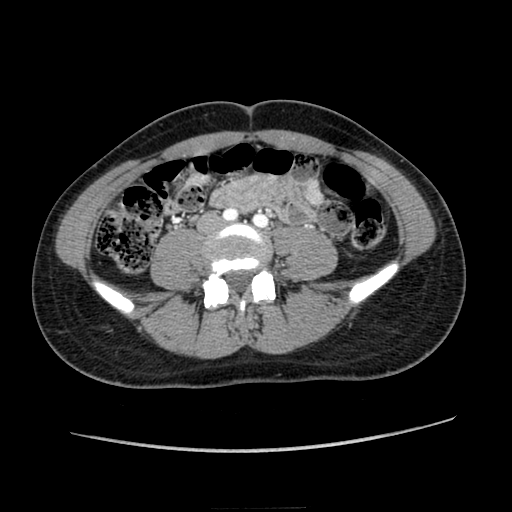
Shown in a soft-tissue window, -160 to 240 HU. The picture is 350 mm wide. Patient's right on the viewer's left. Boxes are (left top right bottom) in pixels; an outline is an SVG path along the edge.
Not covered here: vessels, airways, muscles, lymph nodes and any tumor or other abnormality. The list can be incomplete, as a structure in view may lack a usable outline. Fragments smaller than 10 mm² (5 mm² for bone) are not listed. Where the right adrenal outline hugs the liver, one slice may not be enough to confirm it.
Axial CT image, 15 y, girl, with intravenous contrast.
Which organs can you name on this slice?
Small bowel and large bowel.
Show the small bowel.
Outline M239 142H248L257 148L272 146L315 156L320 163L319 187L343 201L351 210L352 222L348 232L338 235L313 222L285 223L265 205L241 213L236 207L217 208L206 202L197 210L167 215L161 195L139 177L148 168L166 160L212 154Z.
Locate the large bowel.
Outline M132 185H144L153 190L161 198L163 205L162 223L155 239L151 260L138 273L122 271L112 258L102 255L95 247V232L99 221L106 212L118 206L123 189Z; outline M330 161H341L356 169L365 182L367 195L377 198L381 204L385 226L384 234L369 248H359L352 243L353 207L333 193L322 181V171L325 164Z.
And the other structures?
- Bone: outline M96 283L103 284L128 299L133 305L132 309L126 312L113 305L98 291L95 285Z; outline M245 257L254 258L258 261V264L255 267L248 269H230L221 273L218 277L225 281L228 287V297L224 303H218L215 306L211 305L209 307H206L204 304L205 293L203 284L209 279L210 275L215 273L212 269V264L215 261L221 259L234 260L237 258L243 259Z; outline M233 224H243L251 227L259 235L260 241L258 242L251 238L236 234H230L223 237L219 236V233L223 229Z; (240 301 245 310); outline M262 271H266L272 276L275 296L272 300L263 299L254 301L251 282L254 276Z; outline M393 264L397 266L395 271L380 286L359 301L355 302L350 298V292L357 283L369 279L383 269Z
- Body surface (skin): outline M269 100L308 102L342 114L407 159L439 192L455 224L465 263L463 301L444 340L427 357L403 371L361 381L319 379L203 388L140 389L98 381L67 364L42 334L32 301V273L38 242L58 198L104 155L161 116L204 102L255 104Z